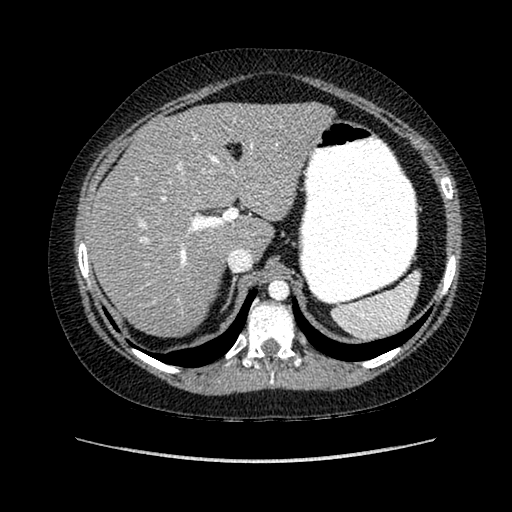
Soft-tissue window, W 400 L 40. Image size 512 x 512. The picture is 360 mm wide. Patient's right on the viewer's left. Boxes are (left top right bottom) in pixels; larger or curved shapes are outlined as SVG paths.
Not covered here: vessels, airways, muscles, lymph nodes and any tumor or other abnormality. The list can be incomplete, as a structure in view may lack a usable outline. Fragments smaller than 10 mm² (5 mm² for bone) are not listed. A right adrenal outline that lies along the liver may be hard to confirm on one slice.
Transverse CT slice, 13 y, male, with intravenous and oral contrast.
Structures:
Liver: outline M216 102H321L334 111L312 135L292 205L284 218L271 223L273 236L257 261L254 262L248 247L234 246L227 254L217 291L203 320L179 337L151 335L138 329L120 313L96 275L90 251L94 198L132 140L147 126L162 118Z; 177.8 cm²
Right lung: outline M251 292L254 293V297L247 310L245 322L233 344L222 355L209 363L199 365L197 367L174 365L156 358L155 356L157 354H168L179 350H186L188 348H196L222 335L235 320L247 296Z; 8.6 cm²
Spinal canal: (259 338 282 356)
Left lung: outline M294 305H296L302 316L319 333L340 344L357 345L383 340L406 330L419 320H421L422 323L418 329L400 345L368 359L347 361L322 352L308 340L296 321Z; 9.6 cm²
Stomach: outline M335 119L351 120L368 127L390 147L413 186L418 223L415 254L401 277L360 297L328 303L313 295L306 284L298 260V242L305 208L304 175L308 158L321 128Z; 85.9 cm²
Spleen: outline M414 269L421 272L418 291L407 320L396 331L374 339H361L348 333L332 319L330 312L334 307L391 290Z; 16.3 cm²
Bones: (78 244 88 276); outline M133 350H137L167 366L173 367L177 371L170 373L167 371L160 370L139 358L133 352Z; outline M240 335H242L245 338V345L231 357H226V354L236 343Z; (243 360 251 365); (248 306 293 358); (295 360 300 365); outline M397 348L399 349L398 352L391 359L374 367H365L363 365L364 362L372 360L382 354Z; (438 177 453 197); outline M452 256L455 259L454 275L447 289L444 292H442L444 285L443 280L447 264Z
Skin surface: outline M230 48L318 50L345 56L374 68L421 106L452 144L471 176L485 229V273L479 302L467 333L449 362L431 380L397 401L369 411L324 419L214 421L181 417L137 405L109 390L84 367L66 338L50 292L48 242L56 200L70 166L98 128L149 78L188 58Z